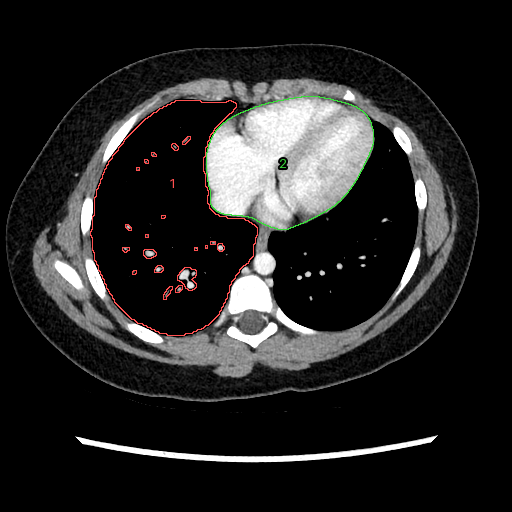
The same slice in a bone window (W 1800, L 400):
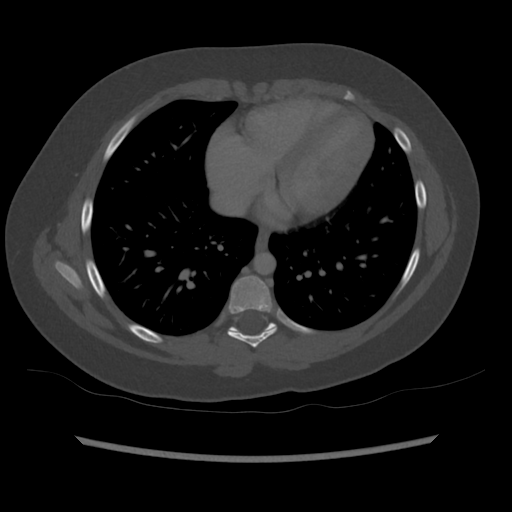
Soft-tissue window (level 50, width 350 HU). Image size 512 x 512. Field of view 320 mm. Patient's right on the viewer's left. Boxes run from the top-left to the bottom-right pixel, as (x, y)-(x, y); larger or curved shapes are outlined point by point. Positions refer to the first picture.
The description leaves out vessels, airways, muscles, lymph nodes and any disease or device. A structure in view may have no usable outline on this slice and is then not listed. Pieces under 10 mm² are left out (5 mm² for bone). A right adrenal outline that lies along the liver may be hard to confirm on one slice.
Axial CT image, girl, 10 years old, IV contrast given.
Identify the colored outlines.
1: right lung
2: heart
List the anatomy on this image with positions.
Right lung at outline (175, 100) (231, 100) (236, 103) (233, 111) (214, 129) (205, 148) (203, 170) (207, 202) (216, 214) (244, 218) (257, 227) (253, 256) (231, 282) (219, 314) (208, 325) (184, 335) (159, 333) (137, 323) (114, 302) (94, 260) (90, 235) (94, 197) (108, 161) (145, 118) with a hole (145, 249) (152, 249) (156, 254) (147, 258) (143, 254) with a hole (185, 267) (196, 271) (191, 279) (196, 286) (191, 290) (177, 279). The heart is at outline (301, 96) (345, 102) (356, 106) (369, 118) (373, 144) (351, 188) (331, 208) (288, 229) (277, 229) (251, 217) (216, 211) (210, 204) (206, 173) (206, 152) (215, 130) (227, 119) (255, 106). Spinal canal at (238, 310)-(263, 333). Esophagus: (256, 227)-(268, 251). Left lung at outline (376, 123) (391, 133) (407, 158) (417, 207) (413, 245) (399, 281) (372, 315) (343, 329) (308, 327) (290, 318) (276, 300) (276, 258) (268, 248) (268, 240) (273, 232) (286, 234) (319, 218) (329, 219) (328, 214) (355, 186) (372, 155). Bones: outline (57, 261) (68, 265) (75, 271) (81, 281) (81, 287) (77, 288) (72, 285) (56, 269) (55, 263); (80, 198)-(92, 233); outline (87, 260) (92, 261) (99, 274) (105, 290) (103, 297) (101, 297) (95, 291) (89, 280) (86, 271); outline (135, 115) (137, 115) (131, 127) (112, 153) (104, 160) (105, 149) (112, 137) (130, 118); outline (129, 324) (136, 324) (146, 328) (158, 335) (162, 340) (157, 343) (143, 340) (129, 329); (216, 315)-(225, 325); outline (271, 322) (275, 324) (276, 330) (264, 340) (262, 340) (255, 347) (244, 341) (233, 338) (227, 333) (228, 329) (231, 326) (233, 326) (243, 334) (257, 335) (261, 333); (228, 276)-(271, 313); outline (278, 309) (291, 321) (311, 330) (312, 332) (304, 333) (293, 329) (283, 323) (276, 315); (344, 90)-(353, 99); outline (397, 127) (405, 133) (410, 141) (411, 150) (408, 153) (402, 148) (394, 135) (394, 129); outline (416, 248) (419, 250) (419, 258) (415, 269) (407, 282) (399, 290) (401, 286) (402, 277) (408, 265) (408, 262) (413, 251); (415, 180)-(426, 208). The skin surface is at outline (303, 43) (344, 46) (390, 64) (429, 97) (461, 140) (477, 181) (479, 216) (469, 267) (451, 309) (439, 326) (405, 356) (367, 375) (322, 389) (195, 402) (128, 393) (92, 376) (41, 333) (22, 307) (10, 278) (4, 243) (6, 221) (12, 200) (33, 162) (76, 102) (105, 77) (133, 62) (189, 48).